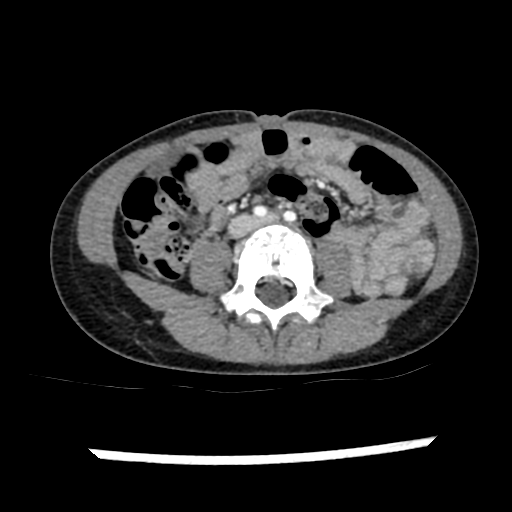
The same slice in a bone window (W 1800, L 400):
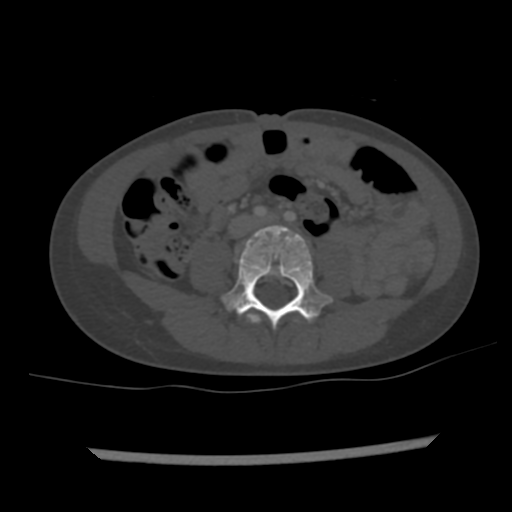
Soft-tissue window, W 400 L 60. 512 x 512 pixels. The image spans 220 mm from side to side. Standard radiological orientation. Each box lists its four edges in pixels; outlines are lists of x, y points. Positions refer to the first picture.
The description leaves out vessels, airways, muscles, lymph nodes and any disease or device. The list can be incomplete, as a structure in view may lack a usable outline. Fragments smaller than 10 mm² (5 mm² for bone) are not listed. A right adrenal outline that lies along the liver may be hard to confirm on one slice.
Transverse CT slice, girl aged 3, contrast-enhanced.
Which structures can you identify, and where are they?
Large intestine at outline (213, 141) (227, 143) (231, 153) (222, 164) (214, 166) (203, 162) (187, 174) (188, 187) (203, 210) (205, 221) (193, 238) (191, 255) (182, 275) (176, 280) (162, 279) (138, 262) (122, 228) (120, 198) (127, 185) (162, 155) (177, 148) (200, 147); outline (279, 171) (293, 174) (313, 190) (330, 196) (336, 201) (342, 211) (342, 216) (329, 234) (318, 239) (307, 235) (302, 229) (296, 208) (268, 190) (266, 187) (268, 177); about 20.5 cm² on this slice. Small intestine at outline (268, 127) (285, 128) (313, 137) (366, 143) (396, 158) (419, 186) (430, 213) (428, 230) (435, 245) (431, 269) (425, 275) (411, 276) (405, 289) (396, 295) (367, 297) (358, 294) (352, 287) (346, 248) (326, 238) (338, 225) (358, 226) (376, 237) (384, 226) (384, 222) (374, 216) (376, 199) (370, 193) (363, 201) (354, 203) (335, 183) (311, 174) (301, 175) (284, 166) (269, 169) (254, 178) (241, 194) (206, 211) (193, 194) (188, 176) (202, 164) (211, 167) (224, 165) (234, 151) (231, 137); about 31.5 cm² on this slice. Skeleton: outline (271, 226) (288, 228) (305, 240) (313, 267) (313, 285) (332, 299) (319, 309) (318, 315) (311, 321) (296, 311) (290, 312) (280, 318) (274, 329) (263, 312) (250, 308) (239, 315) (234, 309) (228, 310) (222, 300) (222, 296) (236, 284) (239, 265) (236, 260) (245, 242) (256, 231) with a hole (272, 274) (288, 277) (297, 289) (295, 297) (277, 309) (264, 305) (254, 294) (257, 280) (263, 275). The outer skin contour is at outline (306, 109) (350, 114) (393, 132) (432, 159) (465, 199) (477, 233) (477, 272) (465, 306) (440, 336) (399, 359) (350, 371) (313, 375) (216, 375) (134, 361) (102, 346) (81, 329) (56, 290) (50, 263) (50, 243) (58, 210) (85, 172) (132, 140) (195, 114) (244, 110) (277, 116).